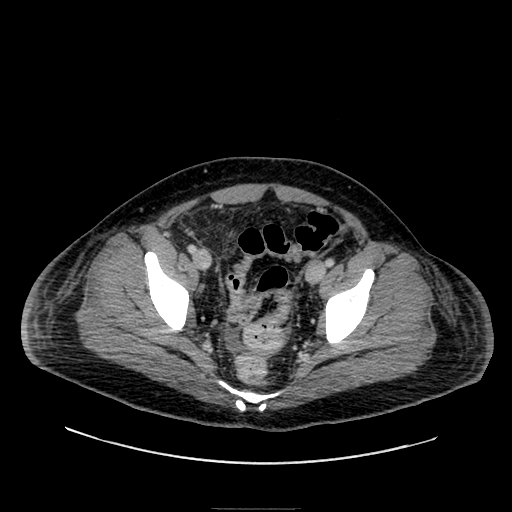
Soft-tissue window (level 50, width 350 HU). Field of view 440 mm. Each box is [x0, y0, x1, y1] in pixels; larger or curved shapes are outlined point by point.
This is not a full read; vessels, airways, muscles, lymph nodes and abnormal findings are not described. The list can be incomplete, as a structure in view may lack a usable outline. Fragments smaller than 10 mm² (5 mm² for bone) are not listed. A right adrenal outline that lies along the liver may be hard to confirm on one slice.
Pediatric CT, axial slice, boy, 15 years old, IV and oral contrast given.
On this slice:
Large intestine: outline 311,209 328,212 340,223 348,225 341,242 316,258 303,256 297,263 270,253 254,258 243,283 243,289 252,292 265,268 276,264 285,266 289,273 285,289 292,297 285,323 270,318 259,319 277,306 269,298 262,301 261,307 246,323 236,325 230,322 227,318 230,295 224,276 244,256 236,245 237,234 246,227 259,228 273,222 280,224 287,238 294,242 294,226 302,223
Rectum: [234, 353, 272, 385]; [242, 320, 285, 351]
Bones: outline 148,252 153,252 156,255 162,271 181,285 188,293 186,317 184,324 180,329 172,329 158,313 151,300 147,269 144,261 144,257; outline 221,381 231,388 240,392 247,392 257,395 277,394 272,397 268,397 257,402 254,402 236,393 231,392 220,383; [236, 400, 245, 410]; [259, 404, 265, 410]; outline 367,269 373,272 374,277 369,289 364,314 350,333 340,341 331,343 326,337 326,304 332,296 355,286
Skin surface: outline 233,156 310,160 350,176 377,195 427,251 467,276 485,300 493,330 491,354 479,378 440,397 374,417 289,431 263,431 247,427 212,427 142,411 34,365 24,352 20,324 28,293 46,265 106,215 152,184 184,168